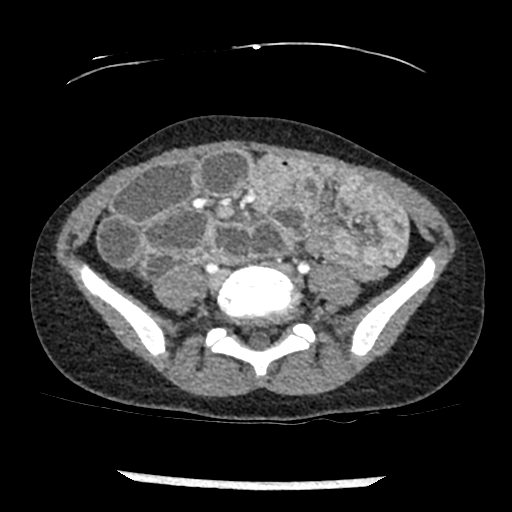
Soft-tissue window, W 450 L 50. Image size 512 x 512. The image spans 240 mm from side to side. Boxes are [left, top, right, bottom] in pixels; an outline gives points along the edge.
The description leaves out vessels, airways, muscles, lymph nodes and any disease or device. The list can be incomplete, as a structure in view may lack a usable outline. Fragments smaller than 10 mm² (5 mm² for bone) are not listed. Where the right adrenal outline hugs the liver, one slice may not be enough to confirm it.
Axial CT, girl aged 5, contrast-enhanced.
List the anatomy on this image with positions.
- Small intestine: outline 230,148 244,150 254,160 264,154 273,154 333,164 353,170 379,185 398,202 408,218 409,236 402,258 393,267 365,263 343,254 325,238 311,235 297,240 293,251 284,256 255,259 237,265 216,261 193,263 150,283 133,270 115,267 102,257 96,244 97,229 100,222 110,215 108,201 111,195 123,183 152,164 182,158 198,160 210,152
- Large intestine: outline 315,236 325,240 343,256 368,266 386,270 388,273 383,277 375,280 358,280 347,269 330,259 320,255 308,253 306,249 306,244 310,238
- Bones: outline 84,266 109,287 146,313 155,322 163,336 163,352 156,355 151,353 131,324 114,307 98,295 92,293 85,286 80,272; outline 297,324 308,325 314,334 314,340 309,343 306,349 293,351 273,359 268,364 263,375 257,375 254,367 248,361 225,353 214,352 211,347 206,344 208,333 215,328 222,328 226,331 225,334 227,336 233,338 242,347 262,352 281,343 294,332 293,327; outline 249,266 260,266 286,277 292,289 290,297 293,299 297,296 290,303 291,307 287,307 282,312 272,311 266,315 229,315 218,302 219,291 222,284 232,273; outline 428,257 431,258 435,265 433,277 412,294 390,316 373,345 365,354 358,355 354,353 351,350 353,336 362,319 403,285
- Skin surface: outline 206,115 275,117 328,130 421,178 456,204 468,220 481,250 485,278 484,312 470,355 445,385 415,403 383,411 331,415 293,423 232,423 117,403 79,387 55,366 38,338 30,304 32,260 47,221 70,195 130,148 171,124